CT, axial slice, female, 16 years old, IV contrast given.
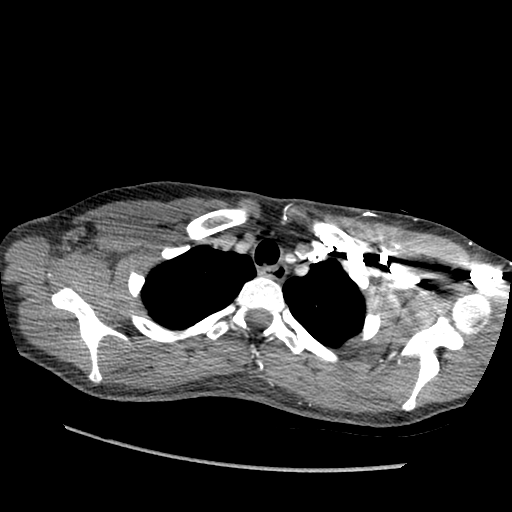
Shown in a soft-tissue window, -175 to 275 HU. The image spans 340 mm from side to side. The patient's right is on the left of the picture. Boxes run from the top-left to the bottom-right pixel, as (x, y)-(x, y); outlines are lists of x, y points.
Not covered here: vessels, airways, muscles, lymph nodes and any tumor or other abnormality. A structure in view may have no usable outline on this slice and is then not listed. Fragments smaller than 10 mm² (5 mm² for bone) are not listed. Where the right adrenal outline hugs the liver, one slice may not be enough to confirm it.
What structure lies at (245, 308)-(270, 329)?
Spinal canal.
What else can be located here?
Right lung: outline (200, 245) (247, 254) (255, 268) (255, 275) (242, 285) (225, 307) (183, 329) (166, 327) (151, 317) (142, 301) (141, 291) (146, 278) (159, 264); 28.5 cm²
Esophagus: (259, 262)-(287, 280); 1.7 cm²
Left lung: outline (330, 259) (341, 267) (363, 299) (361, 328) (338, 345) (319, 341) (292, 314) (282, 290) (291, 278) (302, 278) (312, 270) (312, 265); 20.8 cm²
Bones: outline (64, 288) (70, 288) (74, 291) (90, 306) (96, 317) (104, 325) (122, 334) (127, 339) (116, 335) (106, 334) (99, 340) (96, 348) (96, 359) (101, 379) (98, 381) (89, 377) (92, 371) (91, 354) (89, 348) (81, 337) (78, 318) (73, 312) (57, 308) (52, 302) (52, 296); (128, 272)-(144, 296); outline (229, 306) (233, 306) (233, 311) (222, 316) (215, 322) (224, 322) (227, 325) (227, 329) (215, 339) (210, 338) (203, 332) (176, 339) (171, 342) (158, 341) (150, 338) (140, 331) (132, 320) (133, 315) (144, 317) (169, 332) (180, 334) (208, 316); (162, 245)-(189, 258); outline (220, 209) (243, 210) (245, 212) (245, 220) (240, 224) (217, 231) (199, 240) (190, 237) (186, 228) (193, 220) (204, 214); outline (260, 277) (267, 278) (279, 286) (284, 305) (282, 308) (287, 309) (292, 317) (316, 341) (336, 357) (334, 361) (322, 359) (306, 348) (299, 353) (294, 353) (274, 333) (265, 335) (264, 331) (273, 319) (273, 315) (265, 308) (248, 308) (243, 316) (246, 324) (244, 328) (232, 321) (232, 318) (241, 307) (237, 299) (245, 284) with a hole (285, 321) (295, 330) (295, 334) (284, 325); (259, 362)-(262, 368); (314, 222)-(355, 252); (349, 271)-(368, 289); (363, 313)-(381, 339); outline (441, 315) (448, 320) (448, 323) (461, 336) (463, 344) (459, 349) (453, 350) (439, 345) (433, 350) (439, 364) (438, 372) (422, 386) (415, 397) (414, 407) (405, 409) (402, 406) (409, 399) (417, 381) (420, 357) (415, 354) (402, 355) (402, 351) (411, 343) (415, 335) (421, 331) (424, 326) (433, 325); (452, 293)-(490, 333)
Skin surface: outline (159, 181) (408, 214) (450, 228) (509, 260) (510, 298) (491, 355) (471, 393) (457, 407) (417, 423) (391, 428) (362, 427) (310, 419) (235, 397) (108, 401) (78, 391) (29, 361) (18, 348) (1, 296) (1, 238) (24, 222) (57, 212) (99, 192)